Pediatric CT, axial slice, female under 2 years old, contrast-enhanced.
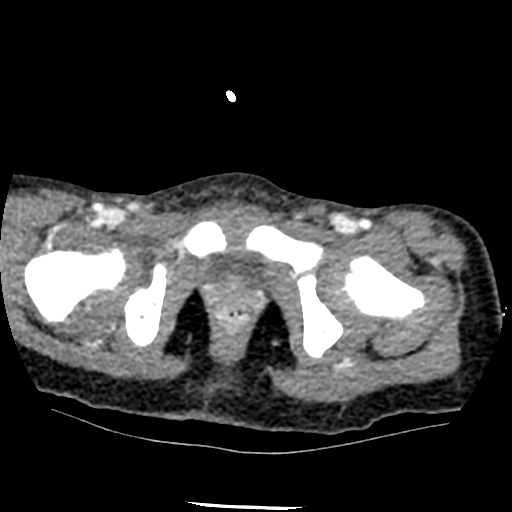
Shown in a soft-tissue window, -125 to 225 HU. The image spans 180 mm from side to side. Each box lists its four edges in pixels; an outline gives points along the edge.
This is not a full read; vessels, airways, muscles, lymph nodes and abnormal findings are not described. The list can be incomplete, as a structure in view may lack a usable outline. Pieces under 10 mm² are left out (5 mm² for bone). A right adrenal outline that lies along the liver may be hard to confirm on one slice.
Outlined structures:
| Structure | Location |
|---|---|
| Right proximal femur | outline (112, 248) (121, 252) (124, 262) (124, 273) (115, 286) (110, 289) (90, 289) (59, 321) (50, 319) (40, 311) (26, 283) (25, 270) (30, 261) (57, 251) (91, 256) |
| Urinary bladder | left=202, top=250, right=272, bottom=289 |
| Rectum | left=216, top=297, right=250, bottom=337 |
| Left femoral head | outline (362, 256) (368, 256) (397, 279) (418, 290) (423, 296) (423, 303) (408, 314) (390, 317) (370, 315) (359, 309) (345, 290) (345, 279) (350, 269) (350, 262) |
| Other bones | left=124, top=264, right=166, bottom=345; left=181, top=221, right=226, bottom=256; outline (264, 225) (271, 226) (295, 240) (312, 243) (321, 248) (322, 252) (316, 264) (309, 269) (296, 273) (293, 266) (288, 262) (273, 260) (258, 250) (249, 249) (246, 246) (248, 236) (254, 228); outline (309, 274) (316, 280) (315, 291) (318, 299) (342, 327) (341, 335) (320, 357) (311, 356) (303, 346) (303, 313) (297, 282) (300, 278) |
| Skin surface | outline (233, 172) (256, 175) (301, 194) (347, 204) (430, 204) (449, 210) (469, 222) (489, 252) (501, 316) (491, 352) (467, 396) (452, 409) (440, 413) (403, 415) (349, 433) (316, 435) (131, 415) (88, 407) (43, 388) (29, 371) (1, 311) (1, 305) (5, 306) (0, 282) (0, 229) (4, 208) (1, 201) (11, 187) (28, 176) (45, 176) (107, 191) (145, 192) |